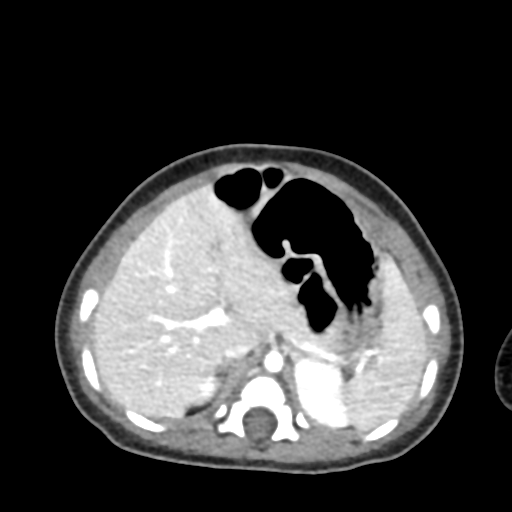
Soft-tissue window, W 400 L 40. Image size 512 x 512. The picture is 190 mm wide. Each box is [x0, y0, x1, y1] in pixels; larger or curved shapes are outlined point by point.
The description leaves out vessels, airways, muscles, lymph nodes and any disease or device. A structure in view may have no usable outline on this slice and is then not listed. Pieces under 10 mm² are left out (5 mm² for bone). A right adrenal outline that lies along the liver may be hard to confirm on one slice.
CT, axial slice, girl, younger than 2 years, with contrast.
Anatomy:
- Liver: outline 207,184 215,198 237,220 251,246 272,268 287,292 287,302 273,329 262,341 238,358 224,355 212,370 201,377 181,416 152,419 125,408 105,387 94,352 94,319 112,274 140,233 170,203
- Right kidney: [192, 375, 220, 406]
- Large intestine: outline 273,164 284,167 287,175 264,197 248,224 244,227 236,216 217,198 212,190 211,183 220,175 238,168
- Right adrenal gland: [216, 357, 236, 375]
- Spinal canal: [243, 406, 276, 439]
- Stomach: outline 294,174 323,182 348,202 368,228 380,252 383,269 377,322 369,345 359,353 347,355 334,343 340,324 340,306 318,264 308,255 291,255 270,263 247,235 246,229 263,201
- Small intestine: outline 293,256 308,257 317,265 335,298 339,310 338,324 334,330 315,333 311,330 303,312 289,308 289,290 274,266
- Left adrenal gland: [280, 342, 304, 363]
- Pancreas: outline 291,313 300,313 303,316 307,327 312,334 331,334 331,350 326,350 312,344 303,343 288,334 282,328 281,322 285,316
- Left kidney: outline 306,358 321,358 338,366 343,381 345,403 351,419 350,426 336,428 323,425 303,410 294,370 296,364
- Spleen: outline 386,251 401,272 417,307 427,354 419,383 405,409 364,432 354,426 345,382 365,371 378,350 385,275 383,255
- Skeleton: [80, 290, 98, 320]; [82, 349, 99, 389]; [126, 410, 163, 431]; [216, 405, 226, 417]; outline 259,376 273,379 281,389 284,397 283,403 291,412 291,425 298,435 297,439 292,440 287,437 278,440 272,439 278,426 278,420 274,412 263,405 251,406 243,414 241,421 244,434 242,436 232,431 219,430 219,426 228,419 233,404 241,400 241,393 245,386; [296, 412, 308, 427]; [365, 419, 397, 440]; [420, 360, 436, 396]; [424, 305, 439, 333]
- Outer skin contour: outline 228,144 313,148 362,166 405,203 445,265 461,310 463,363 453,396 439,422 424,439 398,457 333,473 274,473 182,465 137,455 115,445 99,432 72,400 58,365 54,325 62,290 78,257 116,207 151,174 183,156; [494, 338, 510, 404]